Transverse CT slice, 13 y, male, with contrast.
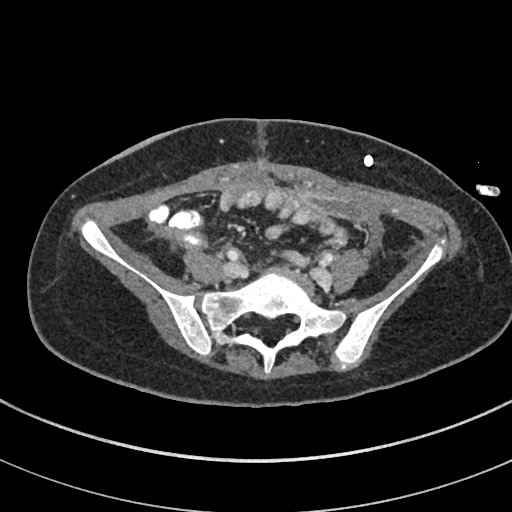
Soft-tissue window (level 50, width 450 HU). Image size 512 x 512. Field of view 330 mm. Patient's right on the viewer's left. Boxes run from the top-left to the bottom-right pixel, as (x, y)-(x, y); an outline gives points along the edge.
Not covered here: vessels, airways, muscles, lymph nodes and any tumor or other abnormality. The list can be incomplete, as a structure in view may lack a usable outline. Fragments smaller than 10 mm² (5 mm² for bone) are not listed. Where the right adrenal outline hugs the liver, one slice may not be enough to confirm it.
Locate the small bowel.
Outline (158, 204) (163, 204) (168, 208) (166, 218) (167, 222) (176, 212) (183, 209) (190, 209) (198, 212) (203, 218) (203, 225) (200, 232) (207, 238) (208, 246) (206, 248) (188, 243) (181, 239) (171, 227) (150, 221) (148, 219) (148, 214) (150, 210); outline (236, 189) (285, 190) (343, 228) (347, 233) (346, 243) (344, 245) (329, 244) (319, 248) (320, 244) (333, 236) (332, 233) (323, 236) (316, 227) (312, 228) (306, 223) (292, 222) (290, 220) (295, 213) (293, 211) (287, 218) (282, 218) (278, 215) (281, 211) (280, 207) (272, 211) (264, 206) (263, 200) (256, 205) (244, 208) (233, 204) (227, 211) (220, 209) (219, 201) (221, 195) (224, 192); (265, 224)-(289, 238); outline (283, 249) (294, 250) (303, 256) (309, 256) (310, 261) (307, 266) (300, 267) (278, 255) (278, 252); area 19.4 cm².
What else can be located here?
Bone: outline (88, 221) (92, 221) (97, 226) (114, 252) (130, 267) (143, 274) (163, 290) (176, 295) (194, 297) (192, 305) (210, 342) (207, 353) (202, 354) (189, 345) (180, 331) (170, 307) (160, 292) (146, 279) (97, 250) (89, 243) (82, 233) (82, 227); outline (272, 273) (296, 284) (319, 308) (340, 312) (345, 319) (332, 331) (316, 336) (308, 335) (297, 344) (278, 349) (267, 372) (261, 352) (251, 345) (231, 340) (249, 334) (268, 348) (274, 348) (300, 327) (301, 318) (292, 312) (270, 317) (250, 310) (235, 317) (223, 328) (222, 335) (216, 337) (208, 314) (202, 310) (202, 302) (206, 294) (236, 291); outline (435, 246) (441, 249) (439, 259) (423, 271) (388, 303) (377, 319) (361, 354) (354, 361) (342, 361) (337, 356) (336, 350) (347, 335) (357, 316) (361, 312) (387, 299) (402, 287) (416, 274)
Body surface (skin): outline (220, 118) (284, 118) (338, 126) (390, 142) (435, 166) (488, 210) (510, 242) (510, 326) (477, 353) (420, 379) (340, 401) (270, 408) (202, 405) (166, 399) (102, 379) (58, 357) (36, 333) (26, 293) (30, 255) (50, 207) (74, 181) (124, 149) (180, 126)